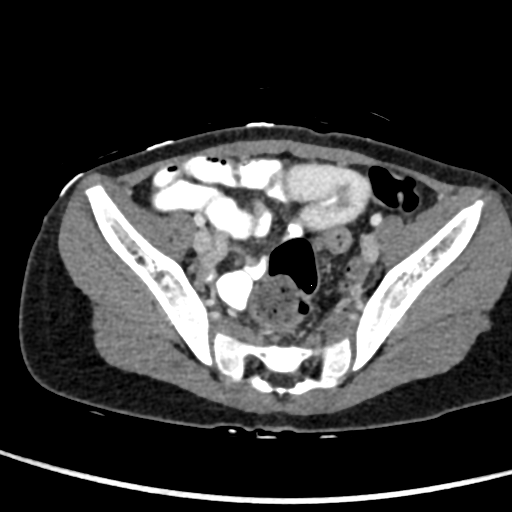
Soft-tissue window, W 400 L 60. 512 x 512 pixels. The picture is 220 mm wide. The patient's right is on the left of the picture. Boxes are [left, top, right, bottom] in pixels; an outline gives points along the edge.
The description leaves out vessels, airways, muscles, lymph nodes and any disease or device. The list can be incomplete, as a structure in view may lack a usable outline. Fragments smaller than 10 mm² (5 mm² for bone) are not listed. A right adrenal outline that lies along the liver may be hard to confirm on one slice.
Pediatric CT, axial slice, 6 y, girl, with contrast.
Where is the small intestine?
Outline 200,155 216,155 233,161 264,157 287,165 319,163 344,167 363,177 368,201 351,221 331,224 319,231 305,227 303,234 285,238 286,228 302,207 299,202 280,200 260,190 216,184 215,188 233,198 242,210 249,212 250,201 255,198 271,213 266,235 229,240 232,246 243,249 252,258 265,256 265,271 252,284 245,306 240,309 221,299 214,287 198,277 198,262 209,248 214,232 210,221 198,212 161,210 151,203 152,179 160,168; about 28.3 cm² on this slice.
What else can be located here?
- Rectum: outline 281,276 286,277 291,285 311,305 311,311 308,315 293,328 285,332 274,331 261,326 254,320 249,310 249,298 255,285 262,279; about 4.7 cm² on this slice
- Large intestine: outline 338,226 351,232 351,245 340,254 324,248 317,251 319,284 312,297 308,297 296,287 287,275 268,275 267,258 273,246 293,237 314,237 329,228; outline 353,256 359,257 364,263 368,265 369,268 367,275 362,282 350,287 345,291 340,292 337,283 344,276 344,265; [367, 164, 421, 215]; about 10.7 cm² on this slice
- Skeleton: outline 97,185 103,188 131,226 183,271 205,308 210,364 197,357 144,281 104,237 86,193 86,190; outline 219,333 240,344 255,347 296,347 310,350 311,353 292,371 277,371 271,369 258,356 247,353 242,358 241,376 236,380 224,373 216,361 214,340; [251, 377, 272, 392]; outline 346,339 349,342 349,364 346,370 336,379 336,383 333,386 313,387 300,394 291,395 287,392 280,393 276,389 293,388 296,384 307,379 319,382 322,379 326,349; outline 478,200 483,203 479,219 465,247 424,287 372,355 360,367 353,369 357,354 357,329 363,310 386,274 460,211
- Outer skin contour: outline 253,122 290,124 365,136 481,173 510,188 509,400 426,421 337,435 225,432 97,409 62,397 33,377 25,364 19,342 22,281 38,230 63,187 76,175 107,160 163,141